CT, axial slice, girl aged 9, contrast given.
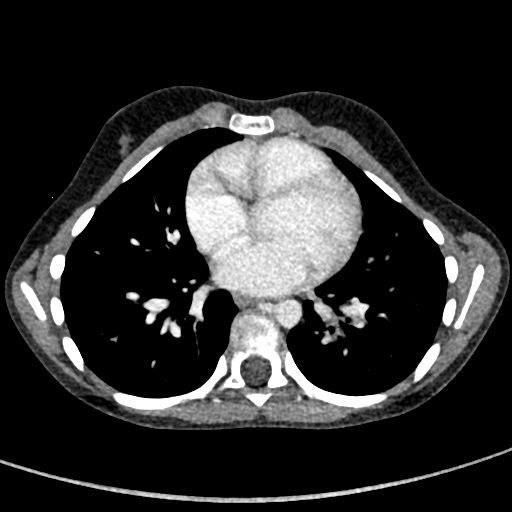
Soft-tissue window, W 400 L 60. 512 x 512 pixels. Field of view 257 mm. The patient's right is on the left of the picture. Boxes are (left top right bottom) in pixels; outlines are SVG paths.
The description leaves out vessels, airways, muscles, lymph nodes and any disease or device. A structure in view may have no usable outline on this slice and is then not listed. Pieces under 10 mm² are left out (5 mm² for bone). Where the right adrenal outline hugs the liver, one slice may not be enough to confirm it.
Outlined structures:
The spinal canal is at outline M256 355L262 356L267 359L271 365V374L269 378L263 383L259 384H253L248 382L241 376L239 372L240 364L246 358Z. The right lung is at outline M214 128L228 130L233 137L215 145L195 162L187 175L183 194L185 225L196 252L205 263V274L200 279L179 276L185 283L179 291L189 295L187 312L175 316L165 313L172 305L169 297L142 296L135 289L123 293L122 303L144 310L143 330L159 324V338L167 334L179 340L184 329L179 318L186 324L192 318L191 331L198 358L202 352L198 324L206 320L204 306L210 297L225 292L235 307L229 322L227 342L211 374L200 385L161 397L129 393L103 379L86 362L72 336L62 302L66 257L96 211L121 186L177 140Z with a hole M168 221L182 233L174 251L163 246V226Z with a hole M131 236L152 250L145 254L132 246L127 241Z with a hole M121 331L123 333L116 344L107 340Z. The left lung is at outline M333 154L344 158L419 222L443 259V308L429 346L404 377L373 393H341L313 383L302 372L288 346L290 335L316 317L322 326L319 329L313 327L311 332L319 338V344L335 348L340 343L341 356L345 360L350 354L345 327L363 330L370 324L367 314L372 304L369 301H363L355 292H344L341 295L343 299L332 304L336 293L323 290L355 264L368 237L366 210L360 192L334 160Z with a hole M387 251L392 259L382 262L381 256Z with a hole M369 254L378 261L366 274L361 266Z with a hole M379 309L386 311L399 327L396 329L376 318L373 314Z. Heart at outline M259 136L290 137L315 148L351 185L360 208L359 236L346 260L320 283L296 293L271 298L240 295L221 284L200 253L186 214L187 187L195 167L209 154L228 144Z. Esophagus at (233 295 258 306). The right nipple region is at (117 128 135 153). Bones at (21 282 45 320); (50 255 64 278); (50 298 63 324); (63 337 82 369); (72 208 93 235); outline M222 356L224 357L226 362V371L211 389L202 397L184 399L162 409H137L119 403L114 397V395L118 393L136 396L140 398H170L188 394L200 388L212 376Z; outline M157 148H159V150L138 171L128 179H123L124 176L141 159Z; outline M255 317L268 320L273 325L277 333L275 350L281 361L280 371L285 378L286 383L278 387H270L268 385V380L272 373L270 361L258 353H251L241 361L239 366V372L244 383L243 385L241 387H224V383L232 372L231 366L234 355L238 352H244L247 349L244 340L248 333L252 331V334L255 336L264 331V327L262 325L253 321Z; outline M234 115L269 117L273 121V129L262 134L241 133L234 130L230 126V122Z; (248 394 269 405); outline M286 353L290 354L293 362L303 376L317 388L327 392L345 396H369L375 394H382L384 395V398L376 403L367 406L350 407L336 405L322 399L310 396L286 371L284 364Z; outline M367 172L372 173L389 186L398 195L400 199L398 201L386 193L366 174Z; outline M435 344L439 346V352L437 357L428 370L419 379L416 380L414 378L418 365L428 350Z; (424 220 443 243); (443 299 455 325); (445 256 457 281); outline M479 265L483 267L482 279L475 291L461 325L459 327H455L454 324L459 317L467 299L472 284L474 271Z. Skin surface at outline M172 86H198L253 99L307 91L329 92L353 99L375 111L388 123L424 176L440 192L494 233L510 253V291L471 357L447 385L405 413L354 427L159 429L118 419L88 405L47 371L24 341L6 307L1 292L6 272L24 238L70 181L108 119L134 100Z.